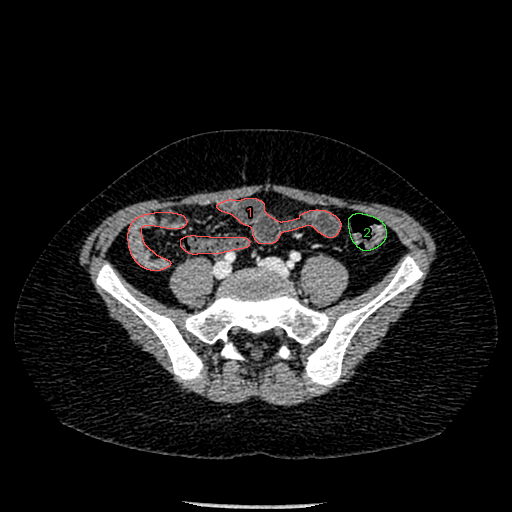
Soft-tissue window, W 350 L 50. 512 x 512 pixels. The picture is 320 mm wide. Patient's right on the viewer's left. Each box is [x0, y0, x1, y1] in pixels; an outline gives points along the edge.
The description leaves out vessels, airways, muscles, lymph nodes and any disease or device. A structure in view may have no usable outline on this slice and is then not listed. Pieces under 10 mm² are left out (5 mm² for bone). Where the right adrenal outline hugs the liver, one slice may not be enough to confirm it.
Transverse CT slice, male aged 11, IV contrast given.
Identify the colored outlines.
1: small bowel
2: large bowel
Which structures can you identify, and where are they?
[{"structure": "small bowel", "location": ["outline 154,212 172,212 181,214 187,221 181,228 166,228 153,225 145,225 141,228 141,235 144,243 157,255 169,260 171,263 169,266 160,270 150,270 140,266 132,257 127,240 128,228 131,222 139,216", "[180, 235, 250, 254]", "outline 244,198 261,200 264,203 266,213 281,222 298,218 304,212 317,209 325,210 335,215 339,219 341,226 338,233 333,237 327,237 312,226 306,225 282,232 275,242 258,243 254,239 249,226 216,207 218,203 225,200 240,200"]},
{"structure": "large bowel", "location": ["[348, 213, 386, 250]"]},
{"structure": "bone", "location": ["outline 106,265 137,301 149,310 171,320 182,339 201,363 201,368 196,376 185,379 176,374 168,351 156,333 131,308 97,282 101,269", "outline 285,296 327,317 325,328 307,343 298,341 278,325 260,331 233,325 226,332 224,340 218,338 211,343 202,340 186,327 188,318 206,310 220,299 257,302", "[222, 345, 241, 359]", "[280, 346, 289, 357]", "outline 408,257 413,260 421,275 377,307 361,322 349,339 341,360 339,376 334,381 328,384 314,381 308,375 306,369 308,358 326,342 336,322 343,315 367,305 389,285 402,262"]},
{"structure": "body surface (skin)", "location": ["outline 238,128 310,132 353,146 394,170 436,204 470,244 493,297 497,334 489,359 472,391 451,420 434,436 403,447 333,459 284,460 262,455 230,459 173,457 120,447 80,433 56,415 39,391 16,344 14,315 22,286 49,241 86,203 160,148 195,134"]}]